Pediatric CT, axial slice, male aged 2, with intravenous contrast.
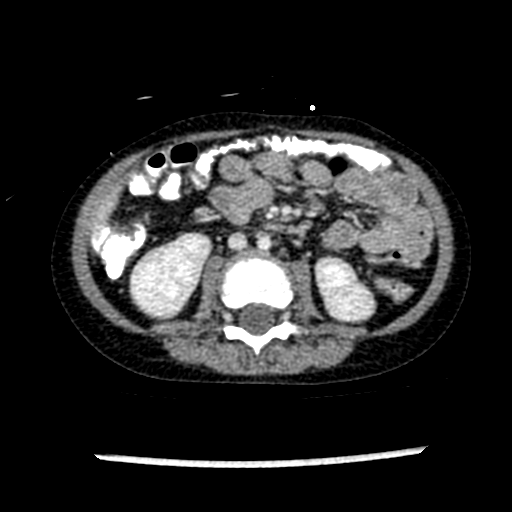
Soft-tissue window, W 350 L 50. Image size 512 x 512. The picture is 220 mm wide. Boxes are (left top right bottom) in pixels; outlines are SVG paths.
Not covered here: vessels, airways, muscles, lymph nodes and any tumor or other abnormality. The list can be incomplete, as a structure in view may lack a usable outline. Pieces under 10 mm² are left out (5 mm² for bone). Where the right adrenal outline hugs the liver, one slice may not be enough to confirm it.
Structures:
| Label | Position |
|---|---|
| Liver | (96 184 123 220) |
| Small bowel | outline M263 151L281 154L297 165L316 160L325 165L334 178L351 167L368 173L380 168L409 176L417 188V203L426 207L433 219L434 235L429 254L416 258L401 247L383 253L364 252L357 243L342 249H328L320 236L337 219L361 233H367L378 223L382 212L374 204L342 193L331 184L286 183L258 169L253 171L272 186L273 200L253 210L246 223L231 222L207 199L206 194L219 184L240 185L244 181L233 182L221 176L218 173L219 160L226 154L252 160Z |
| Large bowel | (90 217 146 279); outline M264 133H290L331 144H355L387 156L392 165L384 169L379 165L373 171L351 165L334 176L325 163L313 157L296 163L284 153L270 149L248 152L233 149L214 161L207 187L175 201L161 200L155 192L135 196L128 189L127 172L166 144L192 139L204 150L216 140Z; (263 219 312 238); outline M397 248L401 249L409 258L419 260L421 262V265L418 268H409L393 261L370 263L367 262L363 257L364 254L384 256Z; outline M375 274H382L385 276H392L400 279L413 289L412 294L401 303H394L372 284L370 278Z |
| Right kidney | outline M184 232L207 235L212 243L211 250L203 264L199 281L182 310L169 319L151 318L132 300L129 290L130 273L147 251Z |
| Left kidney | outline M323 255H336L344 258L352 266L358 278L373 292L377 306L375 313L367 321L347 324L338 321L325 311L314 280V263Z |
| Bone | outline M254 258L275 264L287 277L290 283L291 299L284 307H276L264 302L254 301L239 307H230L224 302L222 298L225 295L223 285L227 272L238 262H246Z; outline M284 322H288L294 326L296 330L291 332L284 339L278 337L271 338L261 346L257 353L250 345L243 340L238 338L229 339L224 331V328L226 326H234L240 327L253 336H261L271 328L278 326Z |
| Body surface (skin) | outline M219 110L329 114L354 118L396 138L439 171L463 211L471 259L462 303L449 327L430 348L394 370L345 383L317 386L207 384L165 381L137 374L105 357L81 335L58 298L51 272L52 243L69 199L100 163L121 148L184 118Z |